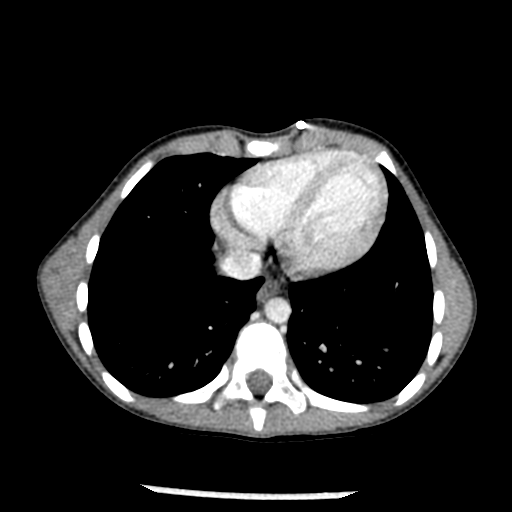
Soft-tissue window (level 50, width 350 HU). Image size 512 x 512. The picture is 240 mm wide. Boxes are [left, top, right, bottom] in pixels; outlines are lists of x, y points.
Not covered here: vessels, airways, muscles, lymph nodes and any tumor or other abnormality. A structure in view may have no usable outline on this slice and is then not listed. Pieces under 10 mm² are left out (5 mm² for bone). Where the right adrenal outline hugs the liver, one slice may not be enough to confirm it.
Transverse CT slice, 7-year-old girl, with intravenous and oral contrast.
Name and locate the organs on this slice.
Right lung: outline 201,153 254,161 226,182 211,201 208,221 212,241 209,251 217,276 239,281 261,278 262,282 255,293 254,309 238,330 229,355 210,381 173,395 145,395 118,380 106,368 96,350 88,320 90,276 102,235 138,182 166,158. The heart is at outline 326,148 353,152 373,160 385,179 385,216 375,240 360,258 322,275 295,279 263,250 227,241 213,230 209,216 216,198 251,167. Spinal canal: [247, 368, 272, 395]. Esophagus at [257, 286, 274, 302]. Left lung at outline 386,172 392,174 402,187 423,234 432,290 431,332 421,364 398,392 378,401 346,401 315,390 301,375 287,340 292,314 289,290 293,283 316,280 346,268 369,251 386,220 389,197. Bones at [76, 283, 87, 310]; [78, 323, 92, 353]; [86, 235, 98, 262]; [102, 372, 132, 401]; outline 148,162 151,164 148,170 136,182 129,192 122,197 122,190 128,180 142,166; outline 224,366 228,370 227,379 223,384 215,389 205,401 197,403 184,403 175,399 176,397 182,394 193,392 210,383 221,372; outline 262,322 271,325 280,333 285,348 285,375 298,392 306,387 322,396 364,406 366,409 358,412 329,410 313,405 304,394 304,409 294,413 281,401 265,399 273,384 273,377 262,368 256,368 245,375 251,399 226,397 224,391 232,379 234,365 238,360 236,346 241,333 248,326; [247, 141, 277, 155]; [250, 407, 265, 430]; [375, 151, 395, 173]; [396, 374, 424, 404]; [425, 233, 436, 266]; [427, 332, 442, 364]; [433, 291, 444, 323]. Skin surface at outline 311,118 336,119 371,130 388,141 406,163 459,253 473,284 475,319 459,357 444,378 411,408 385,423 340,437 294,436 246,441 164,425 121,407 82,372 56,335 38,292 37,275 42,260 124,166 154,141 194,126 224,125 262,132.